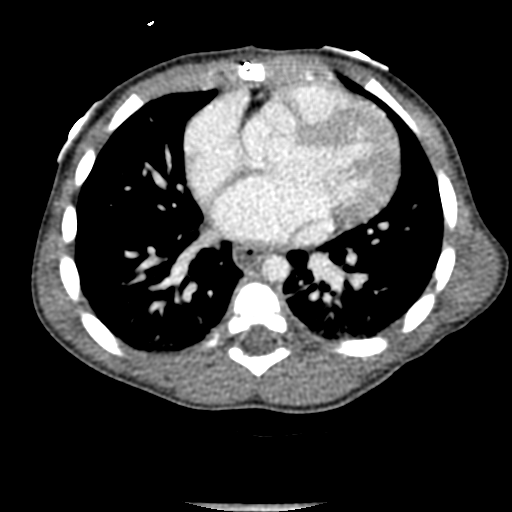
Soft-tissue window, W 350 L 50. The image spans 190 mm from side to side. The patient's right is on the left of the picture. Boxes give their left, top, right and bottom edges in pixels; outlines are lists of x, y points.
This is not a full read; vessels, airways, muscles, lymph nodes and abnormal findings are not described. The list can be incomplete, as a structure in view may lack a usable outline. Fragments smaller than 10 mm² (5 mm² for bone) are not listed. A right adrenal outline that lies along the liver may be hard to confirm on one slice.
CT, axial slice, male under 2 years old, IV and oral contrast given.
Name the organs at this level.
Vertebral canal, right lung, left lung, heart and esophagus.
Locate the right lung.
Outline (207, 91) (214, 95) (185, 121) (182, 133) (184, 180) (175, 185) (178, 191) (190, 195) (201, 213) (201, 221) (195, 229) (195, 237) (171, 261) (168, 273) (148, 289) (172, 290) (168, 301) (183, 308) (199, 289) (189, 273) (193, 260) (203, 250) (220, 251) (226, 245) (240, 275) (221, 317) (200, 339) (176, 346) (157, 335) (144, 346) (137, 347) (106, 325) (83, 291) (76, 264) (80, 193) (103, 147) (133, 114) (149, 102) (170, 94) with a hole (145, 161) (167, 178) (168, 186) (164, 191) (149, 174) (142, 174) with a hole (148, 245) (154, 246) (164, 259) (148, 271) (145, 280) (128, 285) (126, 278) (139, 260) (127, 260) (122, 253) (132, 249) (142, 254) with a hole (157, 299) (168, 302) (161, 316) (146, 311) (147, 306).
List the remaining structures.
- Vertebral canal: left=242, top=324, right=273, bottom=354
- Left lung: outline (387, 110) (397, 115) (413, 133) (435, 176) (442, 213) (439, 255) (421, 293) (394, 320) (372, 333) (353, 333) (344, 329) (326, 334) (307, 325) (292, 311) (289, 304) (291, 295) (284, 291) (284, 283) (293, 268) (287, 256) (294, 250) (307, 255) (306, 267) (314, 286) (308, 298) (313, 302) (320, 301) (326, 307) (335, 304) (346, 289) (358, 291) (368, 280) (364, 272) (355, 268) (357, 255) (353, 250) (350, 248) (346, 252) (342, 263) (336, 263) (323, 247) (344, 232) (368, 223) (388, 204) (397, 188) (402, 167) (401, 145); left=344, top=80, right=362, bottom=92
- Heart: outline (301, 81) (339, 82) (374, 102) (389, 117) (400, 145) (400, 173) (393, 193) (366, 220) (316, 243) (271, 245) (244, 242) (220, 234) (208, 221) (186, 180) (183, 142) (187, 122) (224, 92) (261, 84)
- Esophagus: left=233, top=244, right=264, bottom=270
- Bone: left=60, top=258, right=78, bottom=298; left=62, top=207, right=76, bottom=240; left=75, top=151, right=94, bottom=183; left=83, top=314, right=118, bottom=353; left=110, top=94, right=142, bottom=128; left=229, top=282, right=285, bottom=333; outline (232, 348) (238, 348) (244, 355) (248, 357) (265, 356) (279, 348) (284, 348) (288, 352) (288, 354) (284, 358) (272, 364) (261, 374) (256, 375) (247, 367) (237, 362) (230, 356) (229, 350); left=238, top=61, right=264, bottom=80; left=343, top=338, right=385, bottom=356; outline (372, 79) (376, 81) (408, 114) (414, 123) (413, 126) (411, 126) (384, 100) (366, 88) (366, 85); left=404, top=295, right=433, bottom=330; left=436, top=249, right=454, bottom=289; left=439, top=175, right=457, bottom=226
- Body surface (skin): outline (248, 46) (341, 48) (363, 54) (390, 70) (431, 107) (447, 129) (483, 219) (510, 252) (510, 283) (481, 314) (375, 388) (327, 411) (290, 414) (254, 409) (203, 410) (167, 401) (106, 376) (68, 352) (42, 323) (32, 297) (32, 259) (38, 229) (60, 152) (77, 121) (111, 90) (151, 66) (185, 54)